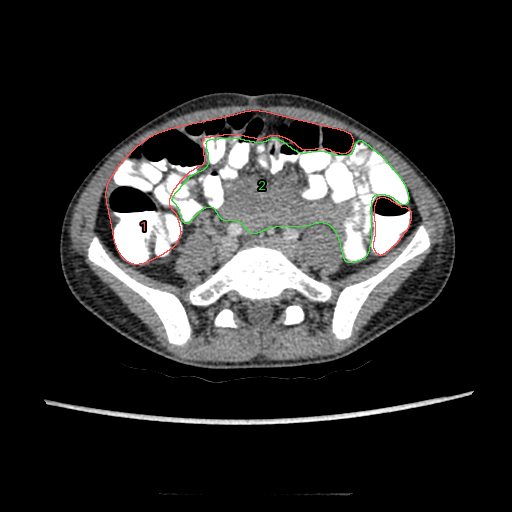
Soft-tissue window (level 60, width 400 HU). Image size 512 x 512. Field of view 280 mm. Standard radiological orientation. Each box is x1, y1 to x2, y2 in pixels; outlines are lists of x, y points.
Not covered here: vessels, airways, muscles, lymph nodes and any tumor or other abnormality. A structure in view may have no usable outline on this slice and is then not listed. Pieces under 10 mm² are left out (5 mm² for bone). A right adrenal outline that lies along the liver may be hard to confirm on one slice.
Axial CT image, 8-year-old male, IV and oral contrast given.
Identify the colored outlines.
1: large bowel
2: small bowel
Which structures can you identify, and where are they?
Large bowel: outline [250, 110, 344, 130, 353, 138, 351, 149, 346, 153, 326, 148, 304, 150, 278, 135, 260, 139, 238, 134, 205, 137, 202, 140, 203, 164, 179, 182, 169, 199, 181, 231, 176, 244, 147, 262, 133, 264, 126, 261, 114, 243, 105, 197, 107, 183, 121, 161, 137, 145, 158, 132]; x1=373 y1=197 x2=411 y2=255
Small bowel: outline [218, 138, 255, 142, 277, 138, 298, 152, 325, 151, 335, 155, 350, 154, 355, 143, 362, 140, 399, 175, 409, 199, 406, 204, 401, 204, 384, 194, 372, 198, 369, 251, 364, 258, 352, 262, 344, 260, 335, 231, 322, 222, 305, 226, 276, 226, 251, 233, 240, 222, 223, 220, 212, 207, 206, 207, 184, 223, 171, 199, 189, 176, 207, 165, 205, 143]
Bone: outline [94, 238, 97, 239, 109, 258, 124, 273, 145, 286, 173, 294, 178, 299, 185, 312, 190, 329, 189, 337, 184, 343, 171, 343, 162, 321, 152, 306, 112, 273, 89, 259, 88, 249]; outline [256, 246, 279, 250, 305, 275, 327, 285, 331, 291, 330, 296, 323, 301, 313, 299, 298, 289, 286, 287, 276, 296, 252, 299, 241, 295, 235, 289, 230, 289, 205, 305, 192, 303, 189, 296, 193, 290, 218, 272, 238, 252]; x1=215 y1=309 x2=235 y2=327; x1=285 y1=305 x2=303 y2=324; outline [421, 226, 427, 234, 429, 246, 398, 266, 375, 285, 358, 310, 353, 321, 350, 335, 343, 339, 338, 338, 332, 330, 332, 325, 340, 294, 348, 286, 365, 281, 386, 268, 407, 247]
Body surface (skin): outline [214, 93, 284, 93, 311, 98, 371, 129, 408, 157, 443, 198, 453, 225, 453, 264, 439, 294, 422, 310, 345, 357, 321, 364, 278, 369, 213, 370, 184, 365, 134, 343, 83, 306, 66, 282, 60, 256, 64, 216, 76, 190, 96, 164, 129, 136, 168, 110]